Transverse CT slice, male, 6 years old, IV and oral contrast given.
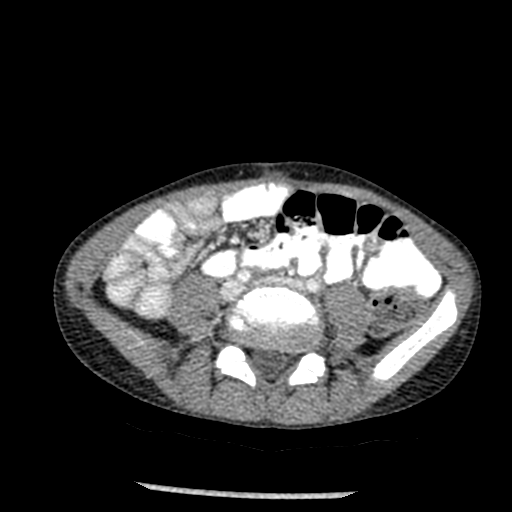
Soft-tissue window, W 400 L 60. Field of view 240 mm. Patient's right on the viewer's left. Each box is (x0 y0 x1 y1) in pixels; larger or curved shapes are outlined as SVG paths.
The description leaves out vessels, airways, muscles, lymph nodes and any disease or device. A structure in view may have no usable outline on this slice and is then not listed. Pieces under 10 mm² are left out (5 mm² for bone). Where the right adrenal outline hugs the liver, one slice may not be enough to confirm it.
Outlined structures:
Small intestine: outline M276 179L287 180L293 187L283 196L274 212L268 217L231 222L211 233L204 240L197 260L174 283L169 305L162 316L149 319L108 299L102 279L107 263L133 229L160 206L199 191L234 189Z. Large intestine at outline M301 187L362 198L390 210L407 225L415 243L441 277L436 293L425 298L428 306L418 320L382 336L371 335L364 329L365 307L370 293L388 287L406 288V285L369 288L356 278L332 284L324 281L322 267L310 277H305L296 272L294 263L275 272L245 267L225 279L200 271L201 264L215 252L230 247L243 248L250 242H270L275 235V213L288 195Z. Bones at outline M227 346H235L243 352L245 357L244 360L255 377V384L253 386L237 377L222 373L221 369L216 365V361L218 359L220 352Z; outline M264 287L287 288L302 295L313 306L317 322L308 323L306 321L302 324H293L287 328L278 325L272 331L273 328L269 324L255 322V325H253L242 314H239L247 329L239 330L234 328L230 324V319L237 314L234 309L238 300H241L245 294Z; (289 353 325 385); outline M447 291H450L454 295V303L457 311L455 321L423 345L392 376L383 380L376 379L373 375L376 365L427 321Z. Skin surface: outline M284 161L324 164L360 176L426 214L465 245L479 272L481 312L471 351L454 379L430 398L389 415L331 427L284 430L239 427L167 411L120 391L86 367L64 339L54 309L56 269L72 240L117 207L189 174L234 163Z.